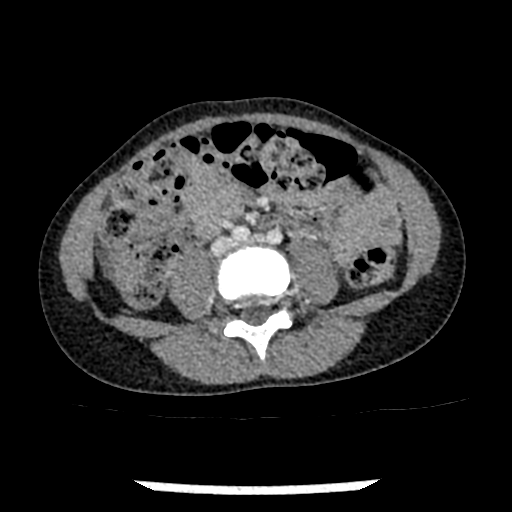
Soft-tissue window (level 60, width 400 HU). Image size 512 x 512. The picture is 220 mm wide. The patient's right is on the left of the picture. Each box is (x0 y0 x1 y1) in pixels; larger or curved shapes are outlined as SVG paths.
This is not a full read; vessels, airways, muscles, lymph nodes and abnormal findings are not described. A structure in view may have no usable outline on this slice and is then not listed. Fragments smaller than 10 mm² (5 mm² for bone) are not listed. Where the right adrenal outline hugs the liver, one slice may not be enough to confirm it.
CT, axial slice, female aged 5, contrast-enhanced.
Outlined structures:
Small intestine: outline M201 135L206 136L222 156L234 155L248 165L258 163L267 177L287 193L315 192L346 176L364 197L371 195L379 184L388 185L402 218V245H373L358 253L345 266L340 265L334 261L328 245L316 235L280 226L260 228V218L270 214L272 208L267 198L258 196L255 206L246 205L238 218L227 217L222 221V234L204 245L186 246L192 220L184 201L189 172L180 148L199 155Z with a hole M293 205L305 208L327 205L332 211L326 216L291 217L287 209Z
Large intestine: outline M186 135L195 136L200 147L199 153L195 154L177 143L187 171L182 200L190 221L189 232L171 267L164 297L150 309H135L126 302L95 255L102 206L112 185L126 168L162 144Z; outline M233 120L287 125L344 140L367 158L377 174V184L371 193L363 195L353 178L346 174L318 189L289 192L275 183L258 161L248 163L234 153L223 154L217 150L211 138L212 127L216 123Z; (346 246 396 288)
Skeleton: outline M247 246L274 250L287 263L290 274L289 282L279 296L251 293L234 299H226L220 293L218 279L224 260L230 254Z; outline M284 309L289 316L291 325L287 328H278L270 336L267 342L263 359L260 357L255 347L245 338L240 336H226L223 332L226 325L231 321L241 320L251 326H260L271 315Z
Outer skin contour: outline M259 97L290 98L320 107L399 149L431 175L455 211L464 243L463 281L449 317L428 342L399 361L362 375L316 385L180 396L129 391L91 376L59 346L48 326L40 300V252L55 214L89 174L155 118L195 102Z